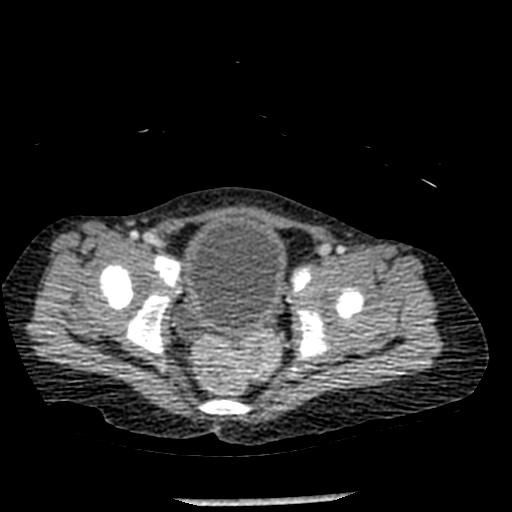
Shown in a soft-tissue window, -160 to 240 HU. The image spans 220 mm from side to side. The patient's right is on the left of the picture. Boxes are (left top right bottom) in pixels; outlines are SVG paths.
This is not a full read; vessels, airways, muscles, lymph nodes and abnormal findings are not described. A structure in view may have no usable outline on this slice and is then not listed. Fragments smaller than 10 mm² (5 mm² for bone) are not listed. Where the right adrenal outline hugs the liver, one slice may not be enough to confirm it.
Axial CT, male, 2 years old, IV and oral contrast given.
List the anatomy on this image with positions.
Upper right femur: (99 263 132 308). Bladder: outline M227 215L245 216L271 228L281 238L286 258L283 290L274 313L259 328L235 335L216 331L201 321L188 301L185 285L188 242L203 225Z. Rectum: outline M265 327L276 330L282 345L281 365L269 380L250 386L243 395H215L201 387L190 363V348L197 337L212 333L238 338Z. Upper left femur: (335 287 366 319). Remaining bones: outline M152 295L166 296L168 298L167 304L161 313L162 316L159 321V336L161 338L160 346L162 350L158 353L135 343L127 336L129 323L143 308L146 300Z; (154 256 179 286); (200 400 249 413); (294 269 310 291); (298 311 326 358). The body surface (skin) is at outline M217 187H247L280 194L360 230L417 247L437 258L450 272L475 312L485 336V365L471 390L452 403L420 413L256 446L235 445L208 437L165 439L141 435L116 427L87 407L56 401L44 395L25 365L1 302V283L28 244L47 226L63 218L138 212L183 194Z.